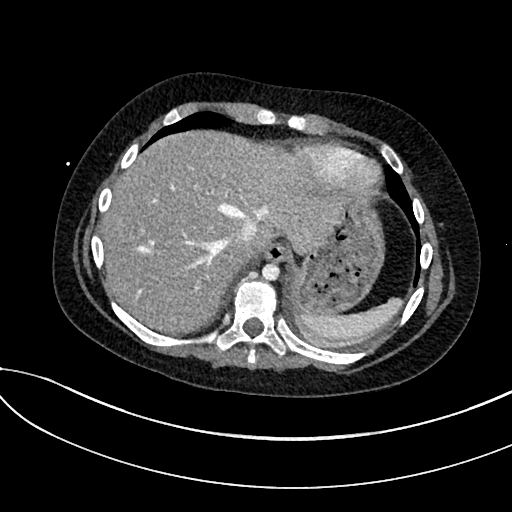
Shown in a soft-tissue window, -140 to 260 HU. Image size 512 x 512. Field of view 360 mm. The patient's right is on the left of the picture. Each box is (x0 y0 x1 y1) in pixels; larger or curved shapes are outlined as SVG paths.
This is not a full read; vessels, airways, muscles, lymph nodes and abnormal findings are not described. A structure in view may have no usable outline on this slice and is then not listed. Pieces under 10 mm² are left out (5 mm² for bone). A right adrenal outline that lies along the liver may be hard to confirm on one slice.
Axial CT image, male, 12 years old, contrast given.
Anatomy:
Liver: outline M198 129L218 130L286 151L307 176L313 189L332 198L339 205L340 212L308 249L296 252L292 243L282 236L247 259L225 286L213 321L199 331L179 336L149 327L114 299L106 281L102 224L111 205L116 182L146 148L165 136Z; 153.7 cm²
Right lung: outline M199 112H212L223 117L227 121V123L216 127H191L183 131L168 133L166 135L154 139L155 134L166 126L175 124L188 116Z; 4.1 cm²
Spinal canal: (243 318 263 336)
Esophagus: (264 245 284 262); 1.5 cm²
Heart: outline M316 143L342 146L374 159L381 166L383 173L380 190L371 196L355 199L332 197L317 190L293 154L299 146Z; 18.3 cm²
Stomach: outline M360 200L374 205L382 225V267L368 293L352 307L334 314L306 313L293 300V289L304 259L340 216L342 205Z; 35.4 cm²
Spleen: outline M392 296H397L403 301L396 313L381 327L359 337L348 339L326 337L307 326L300 316L303 313L309 315L353 314L378 306Z; 10.7 cm²
Left lung: outline M388 167L391 168L400 177L409 196L411 201V209L415 221L417 223V234L415 233L402 209L390 197L386 189L385 171Z; 4.2 cm²
Bones: (91 236 103 266); (98 189 111 211); outline M112 303H114L137 322L156 334L174 340L190 341L188 343H179L173 345H155L152 343H148L144 341L118 317L112 307Z; outline M135 144L137 146L135 159L127 167H122V158L126 152Z; (164 110 180 124); (205 333 215 341); outline M245 282H261L273 290L275 299L271 315L273 330L284 344L286 341L278 328L281 319L297 338L311 346L340 354L362 353L363 355L349 363H331L308 357L288 346L285 352L280 354L264 341L239 340L225 349L220 348L217 344L218 337L227 333L234 324L236 296L240 286Z with a hole M254 315L263 322L264 330L251 339L241 327L247 318Z; (248 350 255 362); (258 110 274 123); (288 117 304 129); outline M385 146H388L394 152L402 166L401 172H398L394 169L383 155L382 151Z; outline M419 288L423 289L421 299L410 316L402 323L403 313L409 299Z; (413 199 424 222); (420 244 432 268)
Skin surface: outline M192 72L228 74L277 86L371 96L412 116L435 139L469 200L480 255L479 283L473 309L456 341L438 361L399 385L342 397L289 399L208 391L173 381L119 357L93 341L68 319L54 290L52 252L58 212L74 167L107 122L130 100L163 80Z